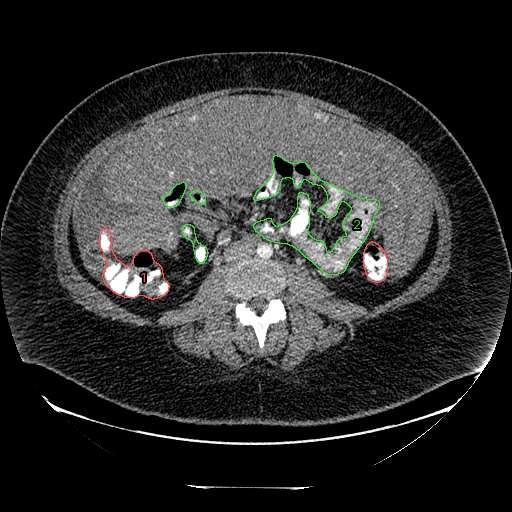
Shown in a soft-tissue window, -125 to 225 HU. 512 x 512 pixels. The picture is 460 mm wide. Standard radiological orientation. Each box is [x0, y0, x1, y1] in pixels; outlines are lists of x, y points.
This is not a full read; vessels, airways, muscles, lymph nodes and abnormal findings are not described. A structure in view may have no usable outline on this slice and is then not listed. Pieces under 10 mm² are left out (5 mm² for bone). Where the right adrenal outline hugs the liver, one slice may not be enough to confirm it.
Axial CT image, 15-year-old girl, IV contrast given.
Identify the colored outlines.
1: large intestine
2: small intestine
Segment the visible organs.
The small intestine is at outline 181,182 186,183 186,188 179,203 173,207 165,205 162,200 162,197 167,194 176,184; outline 185,224 190,224 194,227 194,232 197,241 205,246 207,249 208,253 203,263 199,263 196,260 192,242 183,235 182,226; [189, 190, 205, 205]; outline 274,155 291,163 305,162 321,180 360,198 379,201 366,238 343,272 327,274 291,245 270,241 255,231 253,224 266,218 271,218 276,226 286,222 297,207 298,193 303,192 310,201 308,233 321,240 329,252 336,241 346,235 342,223 351,208 342,201 334,216 325,217 317,210 326,202 326,192 320,185 305,179 296,187 291,178 283,178 275,195 253,199 273,172. The large intestine is at outline 104,227 109,230 110,246 113,253 125,265 129,266 131,264 134,255 139,250 146,249 151,253 154,261 161,266 164,280 169,285 168,291 164,295 153,299 143,295 131,298 124,297 113,292 105,284 102,274 107,261 98,241 101,230; [363, 241, 387, 282]. Bones at outline 271,300 279,300 282,303 285,312 285,317 268,325 264,342 261,347 254,328 250,324 245,325 240,321 236,313 236,306 238,304 243,303 245,307 249,308 259,318 262,316 269,306. Skin surface: outline 213,52 295,52 349,64 401,88 419,100 450,131 490,196 511,256 511,286 500,331 488,362 474,378 447,383 393,409 334,425 195,425 118,407 22,358 2,296 0,239 5,208 24,167 59,120 102,86 152,64.